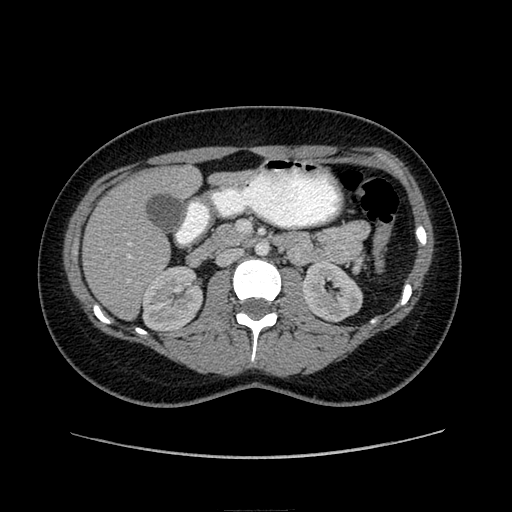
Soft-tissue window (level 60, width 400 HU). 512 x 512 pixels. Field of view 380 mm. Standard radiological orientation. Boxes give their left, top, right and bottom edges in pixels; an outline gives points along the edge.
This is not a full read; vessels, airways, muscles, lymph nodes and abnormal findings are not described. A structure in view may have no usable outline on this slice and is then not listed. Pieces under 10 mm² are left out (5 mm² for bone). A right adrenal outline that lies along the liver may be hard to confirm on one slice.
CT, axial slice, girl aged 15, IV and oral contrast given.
On this slice:
| Structure | Location |
|---|---|
| Liver | outline (171, 165) (194, 166) (201, 174) (202, 183) (184, 200) (157, 192) (145, 202) (144, 212) (153, 226) (166, 236) (170, 256) (164, 268) (145, 286) (137, 316) (124, 320) (110, 311) (88, 284) (82, 261) (86, 226) (95, 208) (117, 184) (138, 172); left=207, top=169, right=254, bottom=187; about 58.0 cm² on this slice |
| Right kidney | outline (174, 266) (185, 266) (194, 272) (202, 292) (201, 304) (194, 317) (185, 325) (169, 331) (157, 331) (149, 327) (144, 321) (142, 305) (144, 292) (160, 273); about 16.9 cm² on this slice |
| Gallbladder | left=147, top=194, right=183, bottom=232; about 5.6 cm² on this slice |
| Stomach | outline (276, 158) (316, 162) (329, 169) (343, 190) (343, 206) (338, 216) (315, 227) (281, 228) (246, 210) (238, 215) (217, 218) (201, 240) (188, 249) (175, 244) (174, 229) (190, 198) (220, 188) (239, 189) (263, 163); about 45.1 cm² on this slice |
| Duodenum | outline (228, 230) (249, 232) (259, 237) (250, 245) (238, 245) (223, 249) (212, 255) (197, 267) (192, 267) (186, 263) (186, 257) (210, 236) (217, 232); left=283, top=231, right=313, bottom=264; about 11.4 cm² on this slice |
| Left kidney | outline (319, 262) (330, 263) (341, 269) (357, 284) (362, 294) (360, 307) (354, 313) (346, 315) (338, 321) (328, 321) (314, 313) (304, 299) (303, 281) (306, 272) (312, 264); about 14.6 cm² on this slice |
| Small intestine | outline (359, 220) (367, 222) (370, 229) (362, 240) (364, 252) (359, 273) (355, 275) (352, 273) (353, 264) (351, 262) (338, 264) (330, 261) (326, 258) (323, 250) (315, 239) (320, 230) (341, 226); about 10.1 cm² on this slice |
| Large intestine | outline (347, 168) (359, 168) (365, 176) (376, 174) (385, 176) (394, 185) (401, 197) (401, 206) (393, 222) (387, 242) (385, 271) (381, 274) (376, 273) (374, 269) (371, 249) (373, 227) (361, 212) (357, 196) (346, 189) (339, 178) (340, 172); about 16.5 cm² on this slice |
| Skeleton | left=94, top=306, right=109, bottom=323; left=136, top=328, right=145, bottom=333; left=233, top=260, right=280, bottom=300; outline (239, 313) (244, 313) (253, 320) (259, 320) (269, 313) (274, 313) (276, 315) (274, 324) (270, 326) (265, 326) (259, 331) (257, 335) (255, 355) (253, 359) (253, 332) (250, 327) (238, 323) (236, 316); left=401, top=285, right=411, bottom=303; left=416, top=226, right=426, bottom=243 |
| Outer skin contour | outline (231, 106) (305, 106) (366, 118) (403, 139) (436, 178) (449, 204) (459, 239) (461, 277) (457, 304) (449, 329) (435, 354) (415, 377) (392, 394) (371, 403) (334, 406) (252, 387) (191, 405) (148, 407) (125, 401) (98, 388) (79, 374) (57, 348) (40, 304) (38, 255) (48, 215) (66, 182) (97, 149) (131, 128) (182, 112) |